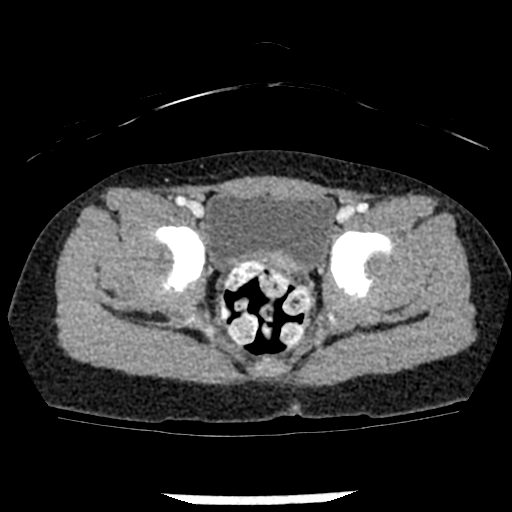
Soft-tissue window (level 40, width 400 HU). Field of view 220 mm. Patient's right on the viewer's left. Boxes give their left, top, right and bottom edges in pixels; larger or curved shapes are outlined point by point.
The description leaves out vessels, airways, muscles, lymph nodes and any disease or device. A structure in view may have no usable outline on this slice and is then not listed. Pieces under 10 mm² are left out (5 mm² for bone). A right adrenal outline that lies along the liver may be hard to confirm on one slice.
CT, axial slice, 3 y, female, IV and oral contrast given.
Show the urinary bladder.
Outline (224, 194) (326, 196) (331, 199) (335, 208) (324, 262) (307, 266) (283, 253) (266, 251) (248, 253) (221, 266) (214, 265) (204, 243) (203, 225) (209, 199); about 14.8 cm² on this slice.
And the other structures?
- Rectum: outline (247, 259) (263, 260) (284, 269) (303, 282) (313, 295) (314, 309) (309, 328) (296, 347) (284, 357) (260, 359) (244, 355) (228, 339) (220, 323) (217, 304) (222, 279) (235, 264); about 14.0 cm² on this slice
- Uterus and cervix: outline (255, 253) (283, 254) (301, 264) (306, 269) (307, 274) (304, 277) (299, 277) (276, 263) (266, 259) (253, 257) (252, 254); about 1.1 cm² on this slice
- Skeleton: left=155, top=226, right=203, bottom=291; left=331, top=231, right=391, bottom=297
- Outer skin contour: outline (246, 150) (306, 152) (397, 172) (446, 194) (481, 223) (510, 263) (507, 298) (510, 303) (483, 371) (467, 395) (445, 407) (396, 417) (290, 417) (224, 425) (139, 423) (83, 415) (55, 406) (42, 394) (16, 343) (10, 306) (30, 250) (49, 221) (81, 193) (121, 170)